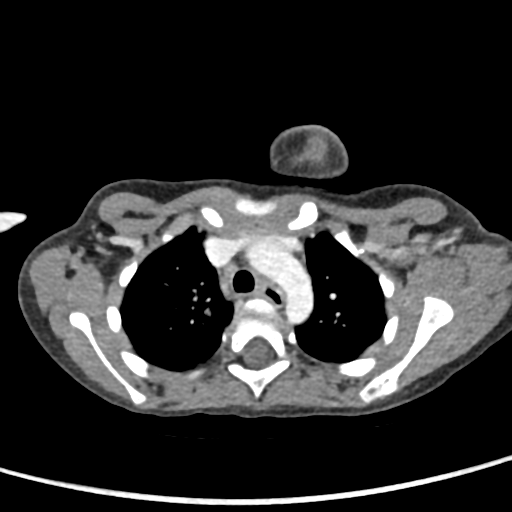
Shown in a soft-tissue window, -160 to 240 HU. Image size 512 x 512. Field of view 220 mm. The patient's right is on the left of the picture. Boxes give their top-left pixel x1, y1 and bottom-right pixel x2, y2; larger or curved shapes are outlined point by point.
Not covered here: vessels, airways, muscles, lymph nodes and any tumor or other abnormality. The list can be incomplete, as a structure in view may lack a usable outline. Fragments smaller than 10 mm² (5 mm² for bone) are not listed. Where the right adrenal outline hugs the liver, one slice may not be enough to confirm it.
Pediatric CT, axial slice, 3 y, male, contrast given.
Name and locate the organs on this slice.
Spinal canal: x1=244 y1=340 x2=271 y2=368
Right lung: outline [190, 229, 199, 236, 199, 247, 215, 271, 217, 289, 230, 306, 231, 316, 221, 326, 219, 342, 208, 355, 187, 367, 170, 367, 147, 359, 136, 348, 122, 320, 122, 306, 132, 279, 147, 258] with a hole [191, 287, 198, 288, 202, 299, 208, 295, 213, 297, 211, 305, 215, 309, 210, 318, 206, 318, 200, 308, 193, 311, 189, 308]
Left lung: outline [321, 234, 328, 234, 362, 264, 375, 277, 381, 291, 381, 311, 385, 321, 381, 332, 355, 356, 342, 360, 323, 359, 309, 353, 299, 343, 296, 334, 298, 328, 311, 320, 316, 309, 316, 292, 308, 268, 306, 246, 308, 241]
Esophagus: x1=257 y1=279 x2=284 y2=309
Skeleton: outline [75, 312, 82, 313, 87, 317, 90, 324, 91, 333, 100, 351, 115, 371, 130, 386, 145, 397, 143, 401, 136, 403, 132, 399, 126, 387, 112, 373, 98, 355, 85, 333, 70, 322, 69, 317, 72, 313]; x1=107 y1=306 x2=120 y2=331; x1=119 y1=262 x2=136 y2=286; x1=121 y1=352 x2=146 y2=376; x1=202 y1=208 x2=220 y2=225; outline [282, 360, 286, 360, 289, 363, 287, 367, 267, 382, 262, 387, 258, 395, 255, 394, 254, 390, 247, 382, 234, 375, 228, 368, 231, 365, 238, 365, 245, 370, 259, 371, 268, 368]; outline [246, 320, 256, 320, 265, 324, 270, 324, 281, 335, 284, 347, 283, 355, 279, 355, 269, 341, 259, 334, 251, 337, 239, 351, 234, 351, 232, 348, 232, 336, 238, 329, 239, 324, 242, 321]; x1=245 y1=299 x2=273 y2=313; x1=291 y1=202 x2=317 y2=228; x1=336 y1=231 x2=363 y2=255; x1=341 y1=358 x2=374 y2=376; outline [426, 297, 437, 298, 444, 301, 453, 312, 451, 319, 440, 326, 430, 336, 400, 372, 396, 380, 396, 388, 393, 391, 382, 394, 370, 401, 364, 400, 360, 395, 361, 391, 376, 377, 399, 363, 408, 353, 415, 339, 424, 309, 424, 299]; x1=379 y1=274 x2=394 y2=297; x1=384 y1=316 x2=397 y2=343
Outer skin contour: outline [302, 125, 325, 128, 340, 140, 346, 154, 341, 178, 345, 186, 354, 189, 389, 184, 426, 186, 451, 197, 489, 228, 510, 236, 509, 336, 429, 393, 387, 411, 353, 417, 151, 416, 106, 401, 76, 381, 53, 360, 31, 331, 18, 296, 22, 266, 40, 242, 71, 222, 98, 191, 117, 181, 134, 178, 261, 180, 270, 172, 274, 141, 284, 131]